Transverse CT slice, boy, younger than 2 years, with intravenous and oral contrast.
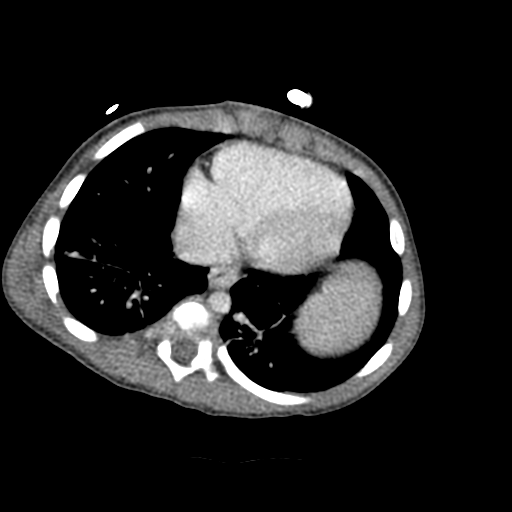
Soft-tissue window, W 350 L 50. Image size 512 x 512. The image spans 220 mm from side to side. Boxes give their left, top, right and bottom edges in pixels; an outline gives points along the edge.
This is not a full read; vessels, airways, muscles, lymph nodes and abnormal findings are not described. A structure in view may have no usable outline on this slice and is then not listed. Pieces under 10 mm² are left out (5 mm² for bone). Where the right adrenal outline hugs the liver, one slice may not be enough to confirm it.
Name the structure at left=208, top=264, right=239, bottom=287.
Esophagus.
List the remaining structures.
Right lung: outline (170, 127) (212, 132) (219, 136) (218, 142) (200, 154) (187, 169) (170, 232) (174, 256) (187, 264) (206, 268) (207, 285) (200, 293) (184, 296) (164, 315) (144, 327) (121, 334) (102, 333) (79, 320) (62, 298) (54, 258) (60, 226) (88, 174) (103, 159) (137, 136)
Spinal canal: left=172, top=340, right=196, bottom=365
Heart: outline (244, 140) (307, 158) (343, 177) (351, 197) (352, 213) (331, 264) (303, 274) (283, 275) (241, 263) (198, 264) (176, 256) (172, 233) (180, 210) (183, 186) (194, 162) (212, 148)
Left lung: outline (349, 174) (362, 180) (379, 201) (387, 216) (389, 243) (401, 264) (401, 284) (393, 325) (379, 348) (343, 381) (316, 391) (269, 389) (252, 380) (234, 362) (228, 351) (229, 342) (220, 334) (220, 324) (232, 309) (230, 290) (250, 272) (312, 280) (304, 297) (289, 315) (288, 332) (295, 343) (314, 358) (336, 360) (352, 354) (371, 339) (380, 321) (384, 285) (377, 269) (364, 259) (342, 255) (344, 239) (355, 211) (347, 179) with a hole (235, 311) (246, 314) (261, 333) (259, 338) (249, 327) (233, 319)
Spleen: outline (351, 259) (369, 264) (378, 274) (381, 305) (377, 323) (369, 338) (353, 351) (337, 357) (317, 357) (304, 350) (296, 338) (296, 312) (308, 298) (323, 291) (324, 281) (339, 264)
Bones: left=43, top=218, right=59, bottom=255; left=43, top=266, right=57, bottom=301; left=60, top=176, right=83, bottom=206; left=64, top=318, right=95, bottom=341; outline (137, 123) (139, 123) (143, 128) (142, 131) (130, 137) (106, 155) (102, 157) (96, 157) (96, 154) (100, 148) (110, 139) (124, 129); outline (164, 340) (167, 340) (170, 345) (170, 359) (179, 366) (185, 368) (189, 368) (191, 366) (192, 360) (198, 353) (198, 347) (200, 342) (206, 340) (210, 342) (211, 361) (209, 364) (209, 370) (216, 374) (216, 376) (213, 379) (209, 380) (206, 371) (202, 367) (199, 367) (176, 380) (168, 365) (158, 354) (158, 346); left=174, top=302, right=207, bottom=329; outline (222, 346) (225, 347) (227, 354) (233, 364) (249, 380) (255, 384) (273, 392) (296, 396) (303, 398) (305, 400) (300, 403) (279, 404) (268, 401) (251, 392) (238, 383) (228, 373) (226, 367) (218, 356) (218, 349); left=359, top=344, right=391, bottom=375; left=390, top=220, right=404, bottom=253; left=399, top=280, right=411, bottom=314
Skin surface: outline (227, 101) (280, 112) (347, 142) (379, 167) (405, 211) (421, 271) (423, 322) (405, 358) (369, 392) (342, 407) (308, 415) (214, 415) (122, 387) (27, 325) (4, 293) (3, 266) (15, 236) (39, 198) (86, 140) (111, 122) (133, 112)